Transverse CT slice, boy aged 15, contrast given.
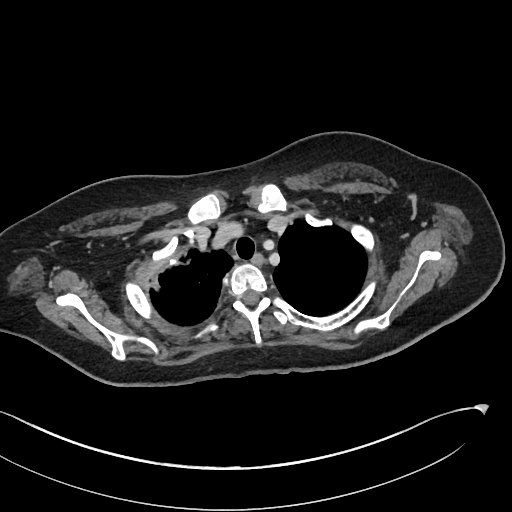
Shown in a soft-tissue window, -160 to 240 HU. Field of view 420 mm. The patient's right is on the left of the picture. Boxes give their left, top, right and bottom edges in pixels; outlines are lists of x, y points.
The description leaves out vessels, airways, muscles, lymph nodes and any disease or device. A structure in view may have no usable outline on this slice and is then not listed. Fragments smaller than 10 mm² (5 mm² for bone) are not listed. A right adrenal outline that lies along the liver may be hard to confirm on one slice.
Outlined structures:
- Right lung: outline (193, 248) (203, 252) (224, 250) (234, 262) (222, 278) (220, 296) (212, 313) (197, 324) (181, 326) (169, 322) (159, 314) (151, 302) (150, 290) (158, 286) (158, 278) (162, 273) (179, 265) (181, 259)
- Spinal canal: left=242, top=290, right=258, bottom=305
- Esophagus: left=253, top=253, right=264, bottom=266
- Left lung: outline (296, 222) (304, 222) (313, 228) (336, 226) (350, 234) (365, 253) (367, 263) (359, 290) (342, 307) (324, 315) (299, 311) (282, 296) (274, 280) (274, 271) (280, 263) (278, 243) (286, 229)
- Bones: outline (68, 293) (75, 294) (82, 301) (92, 318) (100, 325) (114, 333) (128, 337) (124, 339) (121, 343) (125, 356) (123, 359) (119, 359) (112, 354) (113, 348) (108, 338) (103, 332) (91, 323) (76, 307) (72, 305) (61, 306) (56, 302) (58, 297) (64, 296); left=126, top=284, right=149, bottom=317; left=138, top=337, right=156, bottom=351; outline (174, 237) (177, 239) (177, 245) (175, 249) (169, 255) (155, 260) (152, 257) (154, 252) (163, 249); left=188, top=195, right=219, bottom=223; left=232, top=264, right=266, bottom=294; outline (265, 297) (268, 298) (270, 301) (268, 306) (259, 313) (257, 318) (260, 338) (259, 342) (257, 342) (249, 319) (244, 313) (237, 310) (233, 306) (233, 304) (236, 301) (239, 301) (250, 312) (253, 312) (258, 307) (261, 300); left=258, top=185, right=286, bottom=212; outline (372, 283) (374, 285) (373, 291) (365, 305) (349, 320) (337, 327) (328, 330) (321, 330) (314, 327) (308, 327) (294, 323) (296, 319) (295, 318) (289, 318) (284, 323) (282, 323) (274, 314) (275, 312) (279, 312) (284, 315) (286, 314) (274, 302) (277, 298) (288, 304) (299, 313) (309, 317) (323, 318) (331, 316) (345, 309); outline (307, 214) (309, 214) (318, 221) (324, 221) (328, 219) (331, 221) (331, 223) (323, 225) (312, 225) (306, 220); left=352, top=226, right=373, bottom=248; outline (424, 251) (437, 251) (439, 252) (440, 257) (437, 260) (427, 259) (421, 264) (417, 270) (417, 275) (413, 283) (403, 293) (390, 312) (388, 317) (388, 324) (384, 327) (365, 327) (357, 332) (356, 327) (360, 322) (365, 320) (371, 320) (381, 316) (394, 304) (400, 293) (404, 290) (416, 272) (419, 257) (421, 253)
- Skin surface: outline (333, 131) (356, 132) (378, 138) (453, 168) (481, 189) (499, 224) (505, 259) (497, 283) (478, 305) (408, 347) (362, 365) (224, 377) (163, 387) (122, 387) (104, 383) (31, 341) (0, 330) (1, 230) (80, 188) (102, 180) (135, 174) (196, 174) (229, 168) (262, 158) (307, 136)